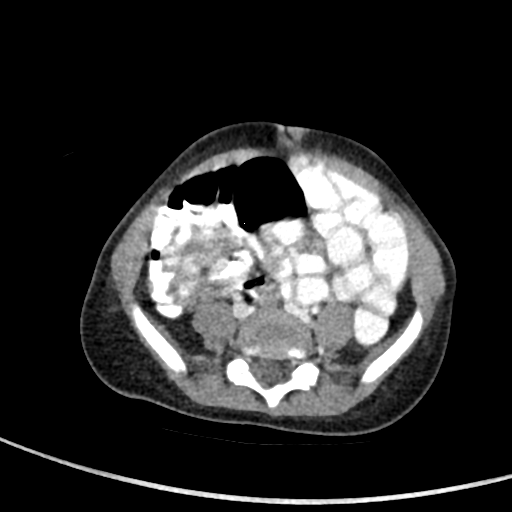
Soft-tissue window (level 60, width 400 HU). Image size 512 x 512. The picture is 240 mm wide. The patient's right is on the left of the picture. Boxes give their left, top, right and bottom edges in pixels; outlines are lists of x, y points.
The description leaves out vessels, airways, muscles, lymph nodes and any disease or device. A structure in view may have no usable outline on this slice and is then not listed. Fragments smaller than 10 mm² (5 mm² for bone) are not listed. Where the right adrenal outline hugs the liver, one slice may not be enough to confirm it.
CT, axial slice, 4 y, female, with contrast.
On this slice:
The large intestine is at outline (152, 248) (158, 248) (177, 256) (180, 263) (180, 277) (182, 279) (195, 279) (199, 284) (199, 295) (196, 301) (176, 318) (169, 318) (161, 314) (155, 307) (150, 295) (147, 282) (147, 266) (149, 253); outline (265, 154) (279, 156) (289, 164) (301, 184) (309, 208) (309, 215) (305, 219) (283, 221) (270, 228) (265, 245) (267, 269) (263, 268) (242, 231) (233, 205) (236, 170) (245, 160). Small intestine: outline (298, 154) (341, 172) (367, 188) (378, 196) (385, 208) (397, 214) (405, 226) (409, 246) (407, 273) (386, 332) (370, 345) (361, 345) (355, 338) (355, 306) (352, 303) (325, 301) (303, 305) (288, 302) (260, 305) (241, 290) (221, 297) (205, 297) (197, 277) (182, 277) (181, 259) (176, 253) (151, 244) (154, 221) (174, 184) (197, 172) (236, 161) (231, 185) (235, 222) (261, 268) (268, 271) (268, 244) (274, 226) (298, 222) (305, 227) (306, 242) (320, 236) (312, 222) (304, 186) (290, 162) (290, 158). The bones are at outline (134, 307) (137, 307) (140, 310) (153, 327) (175, 350) (184, 364) (184, 370) (176, 371) (172, 369) (149, 344) (136, 325) (133, 315); outline (238, 358) (242, 359) (248, 365) (248, 371) (257, 383) (265, 390) (278, 384) (288, 382) (292, 378) (293, 371) (303, 363) (311, 363) (317, 368) (318, 374) (314, 384) (310, 385) (308, 389) (291, 389) (280, 398) (275, 406) (270, 407) (266, 399) (258, 391) (246, 385) (236, 385) (228, 377) (228, 364); left=247, top=349, right=257, bottom=353; left=288, top=348, right=303, bottom=357; outline (417, 311) (419, 311) (421, 315) (422, 322) (418, 334) (413, 341) (400, 356) (373, 381) (363, 381) (362, 378) (367, 368) (400, 337). Skin surface at outline (257, 120) (330, 130) (373, 151) (401, 180) (451, 256) (456, 291) (443, 360) (420, 401) (405, 416) (384, 429) (351, 437) (316, 437) (205, 421) (118, 393) (99, 378) (85, 355) (80, 334) (82, 306) (100, 252) (116, 225) (164, 168) (193, 142) (220, 127).